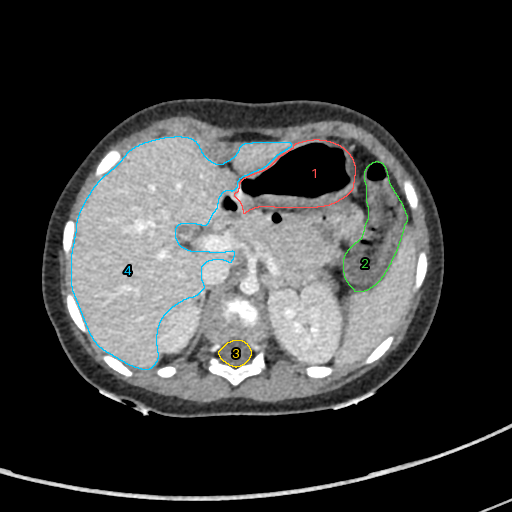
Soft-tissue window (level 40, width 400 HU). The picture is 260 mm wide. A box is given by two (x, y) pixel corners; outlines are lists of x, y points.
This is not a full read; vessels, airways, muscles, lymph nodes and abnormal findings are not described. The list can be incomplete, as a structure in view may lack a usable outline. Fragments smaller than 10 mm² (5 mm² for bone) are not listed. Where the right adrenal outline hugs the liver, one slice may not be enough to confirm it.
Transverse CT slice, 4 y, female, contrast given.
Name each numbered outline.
1: stomach
2: large bowel
3: vertebral canal
4: liver
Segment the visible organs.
[{"structure": "liver", "location": ["outline (174, 136) (196, 141) (203, 154) (216, 164) (232, 158) (244, 143) (290, 142) (291, 146) (263, 168) (240, 178) (234, 190) (224, 191) (206, 225) (181, 223) (176, 227) (175, 237) (182, 247) (191, 251) (232, 250) (234, 256) (231, 262) (213, 259) (201, 267) (204, 288) (197, 295) (173, 306) (163, 316) (156, 335) (157, 361) (151, 368) (141, 369) (106, 352) (93, 340) (72, 291) (71, 253) (79, 212) (97, 182) (135, 146)"]},
{"structure": "right kidney", "location": ["(158, 300)-(199, 353)"]},
{"structure": "gallbladder", "location": ["(178, 225)-(201, 242)"]},
{"structure": "right adrenal", "location": ["(200, 294)-(204, 308)"]},
{"structure": "duodenum", "location": ["outline (226, 192) (229, 193) (239, 204) (241, 217) (238, 221) (232, 223) (223, 233) (214, 234) (209, 232) (208, 228) (212, 218) (219, 209) (220, 200)"]},
{"structure": "vertebral canal", "location": ["(218, 340)-(251, 367)"]},
{"structure": "pancreas", "location": ["outline (257, 208) (262, 212) (277, 244) (285, 256) (298, 267) (317, 275) (320, 280) (311, 280) (299, 287) (286, 285) (281, 280) (280, 271) (272, 254) (261, 242) (258, 241) (252, 246) (248, 246) (241, 239) (230, 233) (229, 229) (232, 225) (239, 222) (245, 214)"]},
{"structure": "stomach", "location": ["outline (313, 139) (338, 144) (350, 154) (355, 165) (352, 190) (329, 205) (259, 206) (243, 213) (240, 202) (234, 196) (240, 181) (265, 169) (295, 143)"]},
{"structure": "small bowel", "location": ["outline (346, 200) (357, 204) (363, 212) (361, 234) (345, 250) (338, 265) (320, 272) (312, 272) (288, 257) (265, 216) (273, 209) (319, 209)"]},
{"structure": "left kidney", "location": ["outline (315, 281) (324, 283) (333, 292) (341, 310) (343, 330) (337, 350) (329, 360) (320, 364) (307, 364) (289, 354) (279, 343) (267, 302) (273, 290) (291, 288) (300, 292) (306, 285)"]},
{"structure": "left adrenal", "location": ["(268, 278)-(277, 289)"]},
{"structure": "spleen", "location": ["outline (409, 227) (414, 230) (416, 263) (413, 290) (405, 316) (369, 355) (355, 363) (338, 367) (335, 359) (346, 334) (350, 297) (355, 293) (368, 292) (383, 279)"]},
{"structure": "large bowel", "location": ["outline (375, 161) (385, 166) (389, 182) (403, 205) (407, 221) (397, 250) (381, 279) (367, 290) (354, 291) (344, 277) (343, 258) (347, 250) (361, 238) (368, 218) (364, 171)"]},
{"structure": "bone", "location": ["(63, 221)-(74, 251)", "(67, 295)-(85, 330)", "(97, 151)-(119, 174)", "(104, 356)-(131, 376)", "(158, 366)-(175, 377)", "outline (259, 354) (262, 354) (264, 364) (260, 371) (256, 374) (245, 377) (236, 384) (233, 384) (227, 378) (221, 375) (211, 372) (209, 369) (209, 367) (212, 364) (212, 359) (215, 359) (222, 365) (227, 365) (232, 369) (236, 370) (241, 366) (251, 364)", "outline (236, 300) (246, 301) (255, 309) (256, 318) (253, 324) (250, 322) (246, 323) (237, 312) (229, 312) (226, 315) (226, 311) (228, 309) (227, 304) (229, 302) (233, 302)", "(307, 366)-(331, 377)", "(367, 337)-(392, 362)", "(404, 182)-(417, 207)", "(416, 253)-(426, 286)"]},
{"structure": "body surface (skin)", "location": ["outline (189, 98) (248, 102) (314, 100) (345, 106) (387, 130) (423, 176) (435, 202) (443, 239) (443, 278) (437, 308) (425, 337) (410, 359) (365, 399) (337, 409) (281, 415) (176, 417) (154, 414) (101, 393) (77, 371) (66, 355) (48, 316) (42, 293) (44, 243) (56, 202) (82, 161) (115, 126) (154, 104)"]}]